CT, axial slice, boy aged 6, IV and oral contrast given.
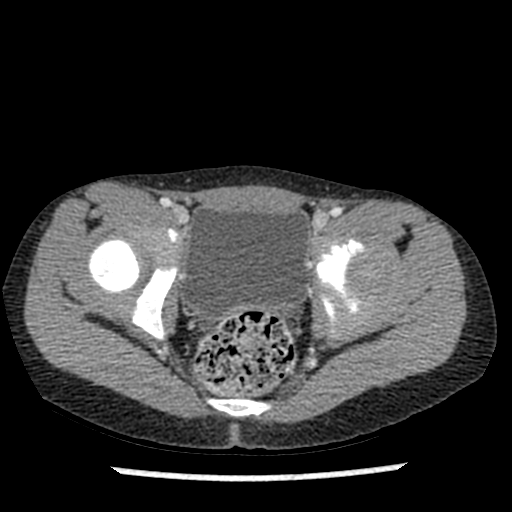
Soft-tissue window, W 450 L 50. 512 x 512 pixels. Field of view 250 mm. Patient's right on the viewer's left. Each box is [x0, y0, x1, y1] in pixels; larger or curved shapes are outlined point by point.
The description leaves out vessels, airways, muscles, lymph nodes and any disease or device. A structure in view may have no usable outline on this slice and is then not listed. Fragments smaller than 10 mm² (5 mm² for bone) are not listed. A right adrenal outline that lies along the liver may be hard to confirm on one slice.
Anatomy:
| Label | Position |
|---|---|
| Urinary bladder | outline 202,206 219,210 302,212 306,215 308,284 291,310 250,304 201,314 192,305 184,289 183,264 194,215 |
| Rectum | outline 257,308 277,315 291,328 295,367 289,377 269,391 232,393 201,385 192,372 192,354 200,335 215,322 |
| Right proximal femur | [90, 240, 138, 289] |
| Other bones | outline 172,268 175,268 176,272 174,280 163,299 160,314 163,336 158,338 135,324 133,322 133,316 137,309 137,299 150,281 154,272 157,269 161,271 169,271; [208, 399, 269, 416]; outline 351,239 359,243 361,246 355,250 354,254 351,252 350,253 349,258 345,264 345,269 343,273 344,282 342,284 342,292 335,289 329,282 323,281 319,276 316,267 318,263 324,259 324,254 332,254 333,246 337,245 341,247 344,244 347,245 349,240; [324, 300, 333, 316] |
| Skin surface | outline 228,165 273,167 394,192 413,200 453,227 479,261 495,311 495,341 478,377 437,405 388,427 345,441 287,450 192,449 153,443 102,428 50,402 24,363 1,299 1,281 35,217 58,196 103,178 |